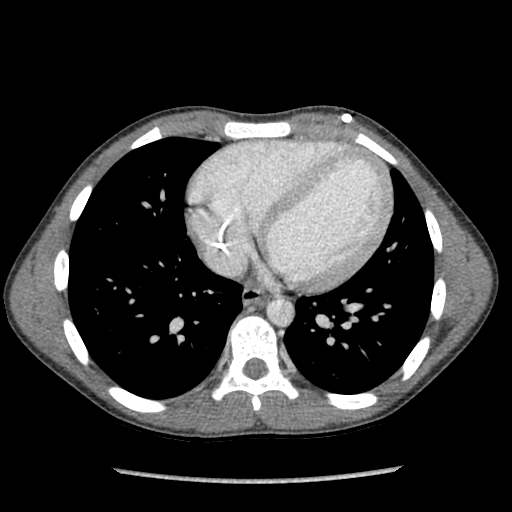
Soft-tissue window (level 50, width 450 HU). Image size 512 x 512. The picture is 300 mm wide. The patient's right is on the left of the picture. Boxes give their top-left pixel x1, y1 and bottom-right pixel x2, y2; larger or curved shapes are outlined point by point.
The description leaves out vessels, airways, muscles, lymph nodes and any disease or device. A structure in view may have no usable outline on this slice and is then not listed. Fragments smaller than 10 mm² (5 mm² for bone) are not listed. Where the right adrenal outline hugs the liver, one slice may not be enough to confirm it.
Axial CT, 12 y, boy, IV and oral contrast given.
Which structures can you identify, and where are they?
[{"structure": "spinal canal", "location": ["x1=244 y1=359 x2=266 y2=378"]},
{"structure": "right lung", "location": ["outline [166, 138, 187, 138, 218, 145, 191, 172, 185, 183, 182, 208, 184, 239, 191, 243, 197, 258, 210, 272, 241, 287, 241, 308, 227, 328, 217, 359, 200, 381, 176, 395, 145, 397, 122, 386, 88, 350, 70, 307, 70, 248, 76, 225, 104, 176, 133, 150] with a hole [161, 187, 166, 189, 167, 199, 163, 203, 157, 196] with a hole [142, 199, 151, 203, 157, 214, 155, 217, 139, 204] with a hole [126, 285, 136, 298, 132, 306, 126, 303, 129, 297, 123, 290] with a hole [207, 287, 224, 293, 203, 294, 201, 291] with a hole [178, 314, 186, 322, 182, 331, 186, 340, 179, 346, 172, 336, 167, 335, 168, 322] with a hole [153, 333, 158, 333, 161, 339, 150, 344, 147, 339]"]},
{"structure": "left lung", "location": ["outline [395, 170, 421, 208, 431, 243, 433, 276, 427, 317, 419, 337, 401, 364, 382, 381, 355, 393, 331, 391, 311, 381, 298, 368, 288, 352, 284, 336, 296, 317, 298, 301, 328, 294, 345, 284, 380, 247, 394, 215, 392, 172] with a hole [394, 240, 398, 241, 398, 246, 388, 254, 385, 248] with a hole [342, 297, 363, 301, 367, 305, 357, 314, 360, 322, 350, 330, 339, 327, 333, 330, 337, 339, 350, 345, 347, 350, 337, 342, 328, 346, 325, 343, 328, 333, 317, 329, 313, 321, 318, 312, 334, 313, 335, 321, 342, 321, 346, 316, 339, 303] with a hole [384, 301, 391, 303, 392, 308, 378, 322, 372, 322, 369, 316, 380, 310] with a hole [359, 345, 368, 354, 371, 364, 359, 351]"]},
{"structure": "heart", "location": ["outline [253, 139, 348, 142, 369, 151, 385, 165, 392, 185, 392, 207, 387, 227, 365, 261, 332, 287, 301, 292, 261, 276, 245, 281, 230, 279, 212, 269, 196, 251, 185, 219, 191, 178, 221, 148]"]},
{"structure": "esophagus", "location": ["x1=243 y1=285 x2=267 y2=307"]},
{"structure": "bones", "location": ["x1=54 y1=252 x2=68 y2=289", "outline [67, 321, 73, 325, 85, 347, 87, 352, 87, 360, 84, 363, 79, 360, 76, 356, 66, 338, 64, 332, 64, 323]", "outline [86, 187, 90, 189, 89, 196, 79, 215, 75, 219, 73, 219, 70, 216, 70, 209, 72, 204, 80, 192]", "outline [113, 388, 120, 388, 138, 397, 155, 402, 161, 406, 161, 410, 137, 411, 131, 409, 117, 401, 112, 396, 110, 391]", "x1=133 y1=128 x2=160 y2=147", "outline [250, 316, 264, 320, 272, 329, 275, 335, 279, 371, 297, 393, 294, 397, 289, 397, 278, 389, 265, 391, 258, 396, 259, 407, 257, 409, 252, 404, 253, 396, 244, 390, 230, 391, 218, 399, 213, 396, 228, 374, 233, 359, 231, 332, 240, 320] with a hole [252, 357, 262, 359, 269, 370, 267, 375, 257, 380, 250, 379, 242, 373, 243, 365]", "x1=225 y1=122 x2=289 y2=137", "x1=330 y1=394 x2=375 y2=409", "outline [360, 134, 366, 136, 383, 148, 393, 157, 394, 161, 391, 162, 386, 160, 369, 148, 359, 143, 357, 141, 357, 137]", "outline [424, 339, 427, 339, 429, 342, 427, 351, 413, 373, 406, 378, 404, 376, 404, 363, 416, 345]", "x1=426 y1=212 x2=441 y2=249", "x1=432 y1=281 x2=445 y2=317"]},
{"structure": "skin surface", "location": ["outline [315, 105, 354, 110, 397, 137, 472, 221, 495, 260, 497, 292, 484, 323, 467, 346, 401, 408, 366, 425, 317, 435, 223, 438, 165, 435, 136, 427, 106, 413, 43, 364, 18, 338, 2, 299, 3, 284, 20, 250, 61, 188, 102, 143, 131, 123, 169, 108, 212, 106, 238, 112, 266, 113]"]}]